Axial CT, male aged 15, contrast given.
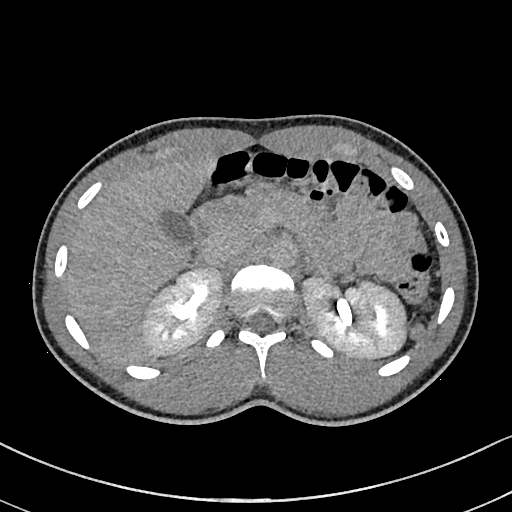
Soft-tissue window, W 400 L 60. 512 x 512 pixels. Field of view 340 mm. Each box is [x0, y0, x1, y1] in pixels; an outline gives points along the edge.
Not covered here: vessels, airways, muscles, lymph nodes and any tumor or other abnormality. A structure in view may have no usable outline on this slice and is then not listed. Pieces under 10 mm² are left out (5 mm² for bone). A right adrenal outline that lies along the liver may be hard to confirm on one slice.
Outlined structures:
The liver is at outline 205,157 214,159 207,181 191,206 186,211 162,208 153,217 156,232 169,245 191,253 190,263 155,289 145,303 141,336 145,349 155,360 150,364 127,365 107,361 91,346 68,298 68,260 74,228 96,196 121,178 164,164. Right kidney at outline 199,269 213,269 221,275 222,293 215,318 205,334 183,351 169,356 151,353 143,336 143,322 150,299 160,290 172,286 182,274. The gallbladder is at outline 163,210 177,212 186,217 192,223 196,230 196,240 192,247 186,248 174,245 167,241 159,233 155,225 155,218 156,215. Duodenum at outline 196,209 199,209 202,212 212,231 201,242 201,254 203,257 204,265 202,267 192,269 190,267 193,261 192,249 196,245 198,240 198,229 193,222 191,215. Pancreas at outline 263,193 287,194 303,203 312,220 319,256 332,275 330,282 322,275 310,271 309,260 291,228 277,225 241,239 227,231 215,230 202,210 204,204 213,199. Large intestine: outline 235,150 246,150 252,154 271,151 355,162 377,172 402,189 409,197 408,204 404,210 391,213 381,198 371,198 362,191 342,193 329,186 302,184 286,177 274,180 250,176 211,187 210,175 216,158; outline 420,236 425,238 427,250 433,258 433,261 428,270 427,295 421,303 413,304 406,301 397,291 396,284 406,270 410,253. Spinal canal: outline 259,313 267,314 273,318 274,326 270,332 261,334 253,331 250,328 251,318. Small intestine: outline 305,186 328,187 343,195 360,192 371,200 382,200 390,214 404,211 415,214 420,232 409,251 404,270 393,283 376,275 364,275 347,283 337,281 318,249 312,214 300,195 300,189. Left kidney: outline 311,277 321,277 328,283 335,296 337,314 347,327 355,321 354,311 345,295 348,289 358,282 373,282 388,290 405,310 407,334 402,345 395,352 377,358 344,355 334,349 318,331 304,304 302,285. The spleen is at [410, 323, 425, 339]. Bones: outline 63,246 67,251 67,260 65,268 59,276 55,272 55,262 56,255 59,249; outline 68,316 73,318 85,336 88,344 86,348 80,345 69,332 66,326 66,318; outline 96,183 98,183 100,187 95,195 83,207 79,207 79,199 91,186; outline 129,366 145,366 157,370 158,373 156,376 152,378 141,379 132,376 128,372 127,369; [207, 330, 223, 347]; outline 256,265 266,265 281,270 291,278 293,282 293,287 291,289 280,288 275,290 261,288 254,291 232,288 232,280 240,270 247,266; outline 243,330 249,331 260,337 277,332 283,332 285,334 283,339 272,344 268,348 263,370 260,367 258,355 255,348 251,344 246,343 240,339 239,334; [312, 340, 332, 357]; outline 403,356 407,356 409,360 400,370 390,375 381,375 379,373 379,370 383,366; outline 394,168 401,170 411,179 413,186 410,189 403,187 395,179 392,173 392,170; [435, 223, 448, 245]; outline 449,288 453,291 453,303 446,316 440,322 438,321 440,306 442,303 444,293. Skin surface at outline 292,114 343,116 390,134 419,156 453,197 473,240 479,281 471,326 451,362 421,392 394,410 367,421 338,426 307,423 261,406 209,423 166,423 122,409 86,387 46,345 36,323 32,302 32,276 38,241 48,213 65,186 106,147 158,122 192,116 273,118.